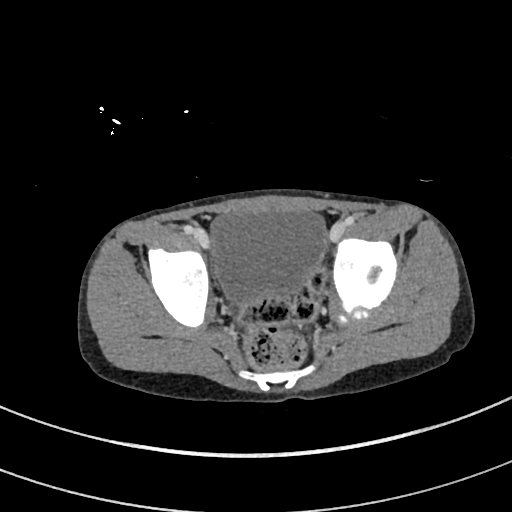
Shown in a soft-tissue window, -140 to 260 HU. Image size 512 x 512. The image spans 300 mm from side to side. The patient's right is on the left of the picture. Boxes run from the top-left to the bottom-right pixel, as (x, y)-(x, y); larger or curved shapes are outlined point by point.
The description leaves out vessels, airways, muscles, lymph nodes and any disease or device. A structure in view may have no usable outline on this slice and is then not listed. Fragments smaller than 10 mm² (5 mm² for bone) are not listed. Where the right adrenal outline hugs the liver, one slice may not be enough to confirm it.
Transverse CT slice, 7 y, boy, contrast given.
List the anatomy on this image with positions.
| Label | Position |
|---|---|
| Urinary bladder | outline (269, 208) (296, 208) (321, 215) (326, 227) (323, 255) (300, 288) (268, 291) (247, 303) (235, 303) (225, 294) (214, 268) (211, 224) (220, 214) |
| Large intestine | outline (321, 265) (325, 266) (326, 277) (325, 284) (317, 299) (318, 316) (315, 320) (301, 324) (262, 323) (251, 326) (243, 326) (239, 323) (238, 315) (244, 306) (264, 294) (300, 290) |
| Rectum | outline (262, 325) (292, 328) (303, 335) (307, 351) (299, 366) (262, 371) (250, 365) (244, 353) (244, 335) (250, 328) |
| Bones | outline (159, 248) (170, 253) (192, 251) (200, 255) (207, 273) (208, 289) (203, 320) (199, 325) (194, 327) (179, 322) (165, 308) (156, 293) (152, 284) (148, 252) (151, 249); outline (310, 366) (312, 366) (313, 369) (310, 372) (300, 376) (295, 381) (295, 383) (289, 388) (285, 386) (288, 382) (286, 379) (278, 382) (266, 381) (265, 383) (269, 388) (267, 390) (264, 390) (258, 385) (258, 383) (255, 380) (243, 377) (240, 374) (243, 371) (249, 372) (253, 375) (272, 374) (275, 372) (300, 371); outline (354, 238) (387, 242) (396, 261) (396, 270) (388, 294) (378, 305) (371, 308) (359, 305) (348, 312) (343, 306) (334, 282) (334, 264) (339, 243) (345, 239); (354, 311)-(367, 318) |
| Skin surface | outline (268, 188) (391, 198) (414, 204) (433, 215) (453, 237) (469, 280) (474, 326) (467, 343) (441, 366) (405, 381) (349, 395) (274, 404) (170, 399) (121, 387) (99, 376) (80, 351) (77, 312) (82, 274) (100, 240) (116, 225) (142, 212) (208, 196) |